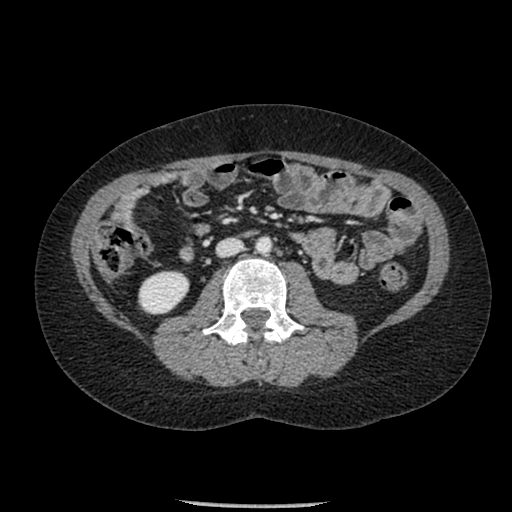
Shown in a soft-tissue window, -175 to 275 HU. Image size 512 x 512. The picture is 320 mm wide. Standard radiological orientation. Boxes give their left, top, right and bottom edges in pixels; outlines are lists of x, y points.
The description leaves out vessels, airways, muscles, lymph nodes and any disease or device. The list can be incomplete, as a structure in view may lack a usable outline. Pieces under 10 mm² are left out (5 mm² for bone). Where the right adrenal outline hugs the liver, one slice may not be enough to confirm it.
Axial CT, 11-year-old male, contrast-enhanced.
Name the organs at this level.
Duodenum, small bowel, large bowel and right kidney.
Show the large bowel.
Outline (101, 220) (109, 220) (142, 230) (153, 247) (148, 255) (113, 279) (105, 277) (100, 272) (92, 250) (92, 233); left=379, top=263, right=408, bottom=291; area 12.6 cm².
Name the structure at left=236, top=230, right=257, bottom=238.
Duodenum.
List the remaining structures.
- Small bowel: outline (223, 163) (237, 164) (239, 167) (238, 174) (230, 185) (223, 188) (214, 187) (206, 183) (203, 189) (207, 194) (207, 200) (202, 205) (194, 207) (184, 205) (182, 202) (184, 187) (182, 182) (176, 179) (159, 185) (142, 196) (135, 204) (128, 221) (111, 215) (113, 208) (125, 194) (145, 182) (171, 172); left=178, top=242, right=193, bottom=263; left=194, top=223, right=210, bottom=236; outline (263, 157) (300, 162) (318, 173) (340, 170) (362, 182) (377, 180) (392, 194) (405, 196) (415, 205) (422, 219) (421, 231) (405, 251) (363, 270) (353, 283) (339, 284) (319, 277) (289, 233) (301, 234) (315, 227) (332, 228) (336, 233) (335, 256) (356, 264) (362, 244) (361, 235) (365, 231) (387, 231) (385, 214) (382, 212) (366, 218) (351, 213) (319, 214) (283, 207) (278, 203) (274, 184) (245, 169) (249, 162); area 51.8 cm²
- Right kidney: left=138, top=271, right=188, bottom=314; area 6.6 cm²
- Bone: outline (252, 259) (266, 261) (279, 270) (285, 281) (285, 312) (302, 328) (293, 330) (288, 337) (280, 341) (267, 339) (264, 334) (273, 331) (266, 325) (270, 312) (258, 306) (248, 307) (240, 312) (245, 324) (243, 330) (247, 335) (245, 341) (233, 344) (213, 331) (204, 333) (205, 329) (216, 324) (224, 314) (223, 287) (230, 270) (238, 262)
- Body surface (skin): outline (238, 104) (295, 104) (361, 120) (414, 147) (460, 192) (475, 219) (483, 243) (491, 284) (491, 306) (483, 339) (471, 364) (443, 395) (408, 413) (350, 429) (311, 429) (266, 419) (249, 419) (213, 429) (184, 431) (140, 423) (108, 409) (82, 391) (61, 369) (44, 338) (34, 294) (38, 245) (44, 226) (61, 196) (92, 164) (122, 142) (187, 116)